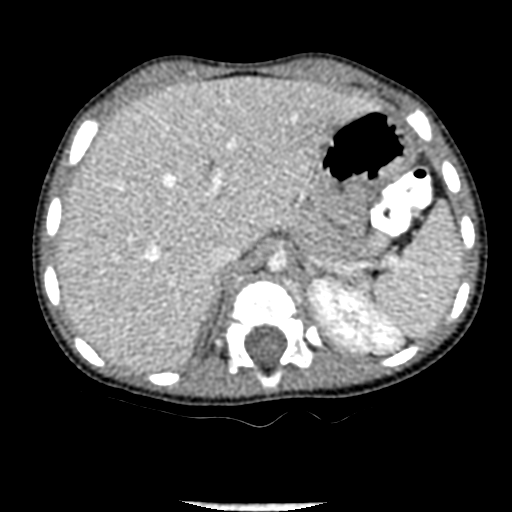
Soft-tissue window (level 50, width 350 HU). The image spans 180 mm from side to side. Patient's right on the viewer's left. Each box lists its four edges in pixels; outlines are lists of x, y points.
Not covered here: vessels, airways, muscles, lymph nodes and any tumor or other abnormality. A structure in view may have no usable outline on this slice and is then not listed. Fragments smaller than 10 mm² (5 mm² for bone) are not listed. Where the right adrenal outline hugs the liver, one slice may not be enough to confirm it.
CT, axial slice, girl under 2 years old, IV and oral contrast given.
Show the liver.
Outline (245, 77) (323, 84) (359, 96) (364, 101) (333, 121) (318, 136) (303, 187) (287, 214) (220, 272) (209, 315) (183, 366) (175, 371) (140, 369) (114, 363) (72, 327) (61, 290) (57, 263) (58, 232) (74, 175) (102, 127) (128, 105) (182, 84).
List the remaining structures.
Right adrenal gland: left=208, top=295, right=219, bottom=325
Spinal canal: left=246, top=327, right=285, bottom=362
Pancreas: outline (302, 208) (312, 211) (340, 232) (365, 244) (367, 248) (366, 256) (359, 261) (345, 261) (332, 257) (310, 244) (297, 233) (292, 224) (292, 216) (296, 211)
Left kidney: outline (316, 279) (349, 286) (374, 300) (400, 329) (404, 337) (403, 345) (387, 354) (353, 353) (331, 345) (323, 337) (308, 302) (307, 288)
Stomach: outline (371, 109) (386, 110) (403, 121) (411, 137) (411, 149) (407, 156) (393, 169) (364, 187) (344, 189) (320, 181) (316, 177) (316, 164) (325, 138) (344, 121)
Large intestine: outline (419, 163) (426, 164) (431, 173) (433, 184) (431, 201) (414, 216) (405, 231) (390, 238) (376, 236) (369, 227) (370, 214) (376, 196) (388, 183)
Spleen: outline (442, 199) (450, 209) (461, 243) (459, 279) (453, 299) (440, 321) (428, 331) (410, 337) (376, 298) (374, 284) (381, 273) (393, 267)
Bones: left=44, top=267, right=59, bottom=304; left=46, top=198, right=61, bottom=234; left=70, top=120, right=97, bottom=163; left=76, top=338, right=103, bottom=365; left=150, top=372, right=178, bottom=385; outline (259, 281) (280, 286) (293, 302) (295, 311) (290, 316) (301, 321) (301, 340) (312, 354) (311, 361) (306, 367) (291, 361) (283, 364) (280, 359) (288, 346) (284, 332) (276, 325) (262, 323) (252, 326) (244, 336) (244, 349) (253, 364) (238, 365) (234, 373) (229, 370) (232, 357) (226, 334) (232, 324) (241, 322) (232, 315) (234, 304) (244, 288); left=262, top=377, right=277, bottom=385; left=306, top=326, right=320, bottom=344; left=384, top=347, right=416, bottom=366; left=407, top=110, right=430, bottom=139; left=442, top=161, right=460, bottom=191; left=451, top=283, right=469, bottom=318; left=461, top=216, right=474, bottom=247
Skin surface: outline (305, 52) (341, 56) (398, 82) (432, 108) (453, 138) (475, 183) (487, 235) (483, 292) (467, 330) (447, 353) (416, 375) (377, 391) (344, 398) (192, 407) (120, 391) (84, 374) (64, 354) (48, 328) (36, 295) (31, 263) (32, 229) (38, 197) (50, 162) (72, 119) (109, 83) (155, 58) (190, 55) (251, 61)